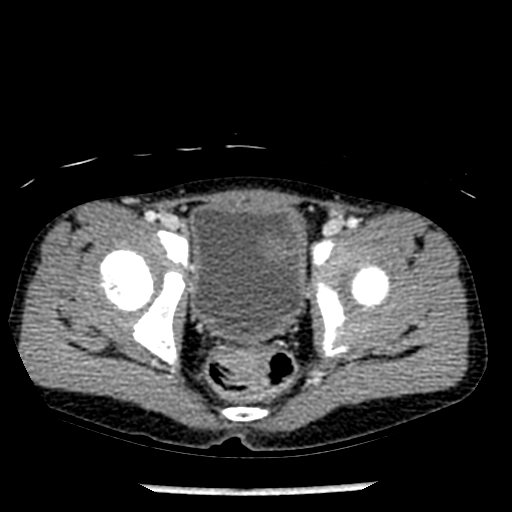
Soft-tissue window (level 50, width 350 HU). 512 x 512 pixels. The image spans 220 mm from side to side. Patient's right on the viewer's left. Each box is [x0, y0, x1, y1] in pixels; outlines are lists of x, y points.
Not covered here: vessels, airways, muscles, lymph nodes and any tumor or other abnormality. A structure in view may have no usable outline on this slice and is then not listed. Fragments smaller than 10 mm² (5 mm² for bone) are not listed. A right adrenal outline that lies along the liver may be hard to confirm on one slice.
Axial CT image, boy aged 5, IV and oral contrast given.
Structures:
- Right femoral head: outline 118,251 129,251 140,256 149,273 151,291 146,301 136,309 128,310 114,305 106,299 100,289 100,266 108,255
- Urinary bladder: outline 232,201 290,205 302,215 305,225 303,308 285,329 259,342 229,339 210,331 196,319 192,308 195,253 191,213 201,205
- Rectum: outline 275,343 283,344 291,351 298,368 291,383 277,395 259,403 230,403 220,397 206,380 204,367 210,353 217,346 260,346
- Left femoral head: [351, 266, 390, 307]
- Other bones: outline 171,271 180,274 184,284 172,317 172,337 175,348 175,358 172,363 148,349 137,341 133,335 135,331 133,328 134,325 149,310 159,296 163,289 164,276; [157, 230, 187, 265]; [223, 407, 267, 420]; [313, 241, 333, 264]; outline 319,283 322,283 335,293 344,316 344,319 341,324 335,328 336,335 331,343 331,349 333,350 343,346 345,347 345,350 332,355 327,355 324,349 323,342 325,338 325,326 323,316 317,301 318,298 316,295 318,292
- Skin surface: outline 226,176 269,176 310,182 408,208 441,227 456,242 468,262 483,317 486,358 473,388 456,403 407,423 332,445 293,451 265,452 236,444 208,448 169,445 100,427 53,407 28,372 11,326 16,283 35,237 55,217 85,202